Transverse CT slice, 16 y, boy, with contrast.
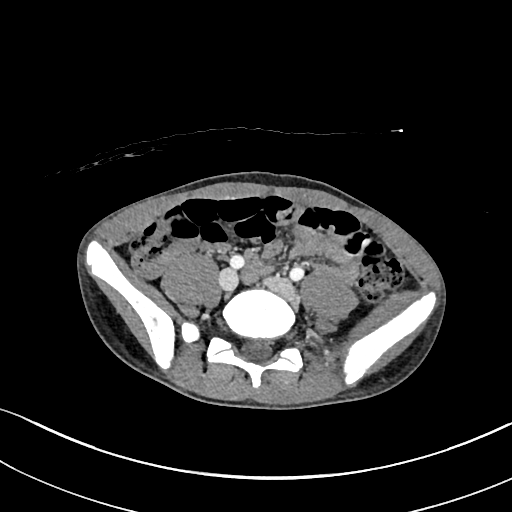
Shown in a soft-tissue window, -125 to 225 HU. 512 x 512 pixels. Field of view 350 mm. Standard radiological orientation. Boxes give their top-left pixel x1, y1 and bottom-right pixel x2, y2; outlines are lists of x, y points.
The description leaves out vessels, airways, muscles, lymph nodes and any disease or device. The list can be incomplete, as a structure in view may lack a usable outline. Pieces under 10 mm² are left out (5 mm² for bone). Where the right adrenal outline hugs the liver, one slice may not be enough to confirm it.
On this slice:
Small intestine: outline [267, 194, 353, 213, 371, 235, 361, 251, 357, 279, 351, 281, 342, 268, 329, 259, 301, 256, 281, 261, 271, 273, 251, 285, 245, 285, 240, 281, 239, 273, 246, 262, 235, 250, 186, 251, 174, 258, 153, 280, 141, 279, 133, 272, 128, 242, 174, 204, 189, 197, 235, 198]
Large intestine: x1=357 y1=240 x2=405 y2=302
Bones: outline [93, 241, 106, 251, 122, 275, 170, 318, 174, 335, 173, 351, 168, 367, 163, 368, 156, 361, 146, 327, 132, 305, 114, 287, 92, 272, 92, 267, 87, 262, 87, 249]; x1=182 y1=323 x2=198 y2=342; outline [214, 337, 220, 338, 229, 343, 230, 347, 228, 348, 233, 352, 233, 354, 248, 363, 265, 367, 277, 361, 281, 357, 280, 354, 285, 349, 295, 348, 299, 352, 302, 365, 297, 371, 294, 372, 289, 370, 266, 368, 260, 375, 259, 385, 254, 387, 250, 374, 242, 367, 223, 362, 210, 362, 208, 360, 208, 347, 210, 341]; outline [249, 290, 270, 292, 281, 298, 290, 307, 294, 320, 284, 333, 273, 337, 252, 337, 239, 334, 229, 326, 223, 314, 224, 308, 235, 296]; outline [431, 292, 435, 297, 435, 301, 426, 318, 412, 331, 387, 348, 360, 377, 351, 383, 347, 383, 345, 364, 350, 348, 357, 341, 385, 325, 413, 303]
Skin surface: outline [253, 171, 291, 174, 329, 184, 395, 222, 432, 258, 445, 289, 443, 316, 426, 356, 400, 383, 371, 397, 297, 409, 217, 405, 188, 397, 140, 373, 116, 356, 101, 339, 86, 311, 78, 280, 78, 249, 86, 233, 109, 214, 149, 196, 210, 176]